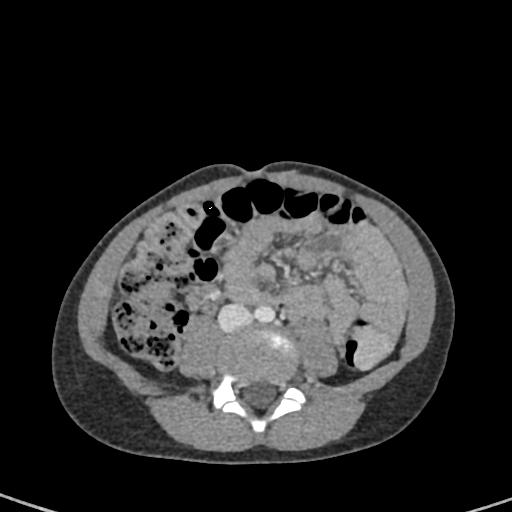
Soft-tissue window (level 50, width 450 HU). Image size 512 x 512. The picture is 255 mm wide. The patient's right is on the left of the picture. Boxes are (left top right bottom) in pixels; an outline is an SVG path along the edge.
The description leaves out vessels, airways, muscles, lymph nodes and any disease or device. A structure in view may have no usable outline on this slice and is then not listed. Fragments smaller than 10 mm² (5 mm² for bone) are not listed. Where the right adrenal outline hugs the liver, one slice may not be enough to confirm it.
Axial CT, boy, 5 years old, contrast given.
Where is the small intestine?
Outline M254 177L338 194L354 202L371 218L393 248L407 281V306L398 334L358 314L343 331L342 344L336 345L332 330L325 321L309 318L292 321L285 308L279 310L271 304L258 306L232 300L223 301L214 316L191 314L185 296L191 285L192 257L186 251L205 216L202 202Z with a hole M305 229L316 235L295 252L298 266L309 270L320 258L326 266L333 256L344 257L366 291L365 304L357 303L349 295L337 275L316 284L277 288L274 284L276 271L271 265L257 269L252 267L259 253L270 245L273 233Z with a hole M220 269L226 276V289L216 300L205 301L203 298L216 289L214 280Z.
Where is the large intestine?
Outline M190 203L199 205L203 214L184 250L190 258L188 287L184 294L189 318L178 365L162 371L123 349L114 331L111 313L120 269L134 258L135 246L144 229L170 208Z; (343 317 397 371).
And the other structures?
Skeleton: outline M227 376L231 378L230 385L235 400L243 409V414H239L232 411H225L222 408L216 406L214 403V392Z; (253 421 264 431); (273 336 284 345); outline M290 388L298 390L303 395V402L298 409L290 411L278 417H274V411Z
Outer skin contour: outline M289 161L328 168L389 198L419 225L439 255L453 294L454 324L441 377L424 408L405 428L381 443L335 457L290 463L224 464L157 458L116 449L89 435L70 417L58 397L51 353L62 300L91 250L132 209L191 172L216 164L258 170Z